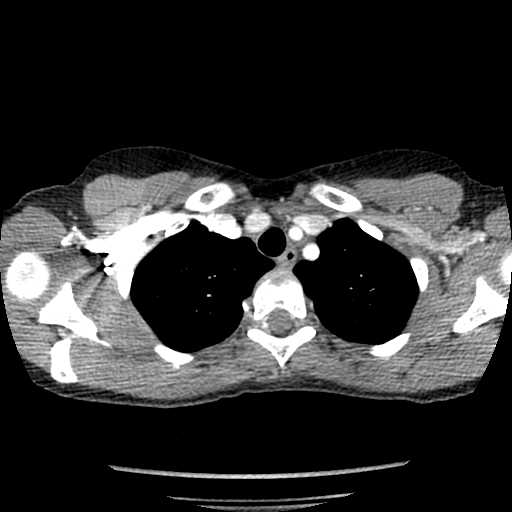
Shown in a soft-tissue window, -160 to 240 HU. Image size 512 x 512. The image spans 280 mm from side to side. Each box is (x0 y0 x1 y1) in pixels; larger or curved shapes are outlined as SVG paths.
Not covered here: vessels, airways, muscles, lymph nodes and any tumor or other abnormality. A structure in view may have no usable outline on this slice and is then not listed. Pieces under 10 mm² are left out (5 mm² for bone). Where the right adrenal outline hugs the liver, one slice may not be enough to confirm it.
Transverse CT slice, 12-year-old male, with intravenous and oral contrast.
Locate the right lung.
Outline M194 222L229 240L249 239L273 265L257 278L251 291L241 300V317L227 336L198 349L182 351L165 343L142 315L132 299V281L139 265L149 254Z; 35.1 cm².
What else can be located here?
Spinal canal: outline M275 310H283L287 312L291 317L290 327L283 332L273 331L268 325V317Z
Esophagus: (279 248 298 266)
Left lung: outline M343 219L350 220L365 234L399 254L415 278L417 294L402 327L379 343L352 341L328 328L294 271L301 262H314L320 256L318 237Z; 29.9 cm²
Bones: outline M22 253H33L44 262L43 264L47 269L48 279L45 286L46 288L37 297L21 299L12 293L7 287L6 276L8 269L15 258Z; outline M66 282L70 284L73 299L81 312L95 325L96 337L109 345H104L87 337H72L74 332L71 329L61 324L42 323L39 320L40 310L57 294Z; outline M67 337H69L71 341L69 345L68 354L70 359V366L77 380L66 382L59 381L52 376L51 355L49 352L56 342L63 340Z; (117 268 133 298); outline M158 345H162L175 352L187 354L192 358L189 361L180 364L176 368L170 361L165 360L155 350L156 346Z; (166 218 187 236); outline M215 184H224L231 191L232 195L224 203L210 211H199L194 207H191L186 202L188 198L199 189L207 186H212Z; outline M306 326L312 327L315 330V334L310 339L299 345L287 358L282 366L267 348L251 339L247 334L250 329L255 328L275 338H285L293 335L301 328Z; outline M268 279L271 284L276 286L287 280L294 281L300 286L305 305L304 317L299 318L292 316L283 307L276 306L264 316V319H254L253 315L255 308L253 299L255 293L261 284Z; outline M322 185L332 187L352 195L358 200L361 206L360 208L346 212L340 211L321 202L314 194L313 190L317 186Z; (358 220 382 239); outline M402 334L409 335L406 342L397 351L389 356H378L371 352L375 346L384 344Z; outline M413 258H419L422 260L427 268L428 281L425 289L423 290L420 288L411 264V260Z; outline M480 276L493 290L506 299L504 312L498 316L482 322L471 330L466 332H456L453 329L454 324L472 304L476 294V280Z; (501 254 511 283)
Skin surface: outline M136 146L173 148L264 177L283 176L381 150L416 149L445 156L472 177L494 187L510 211V303L489 360L475 386L460 399L434 403L284 391L244 394L176 408L88 402L63 397L41 387L26 368L1 301V216L27 193L69 181L98 156Z